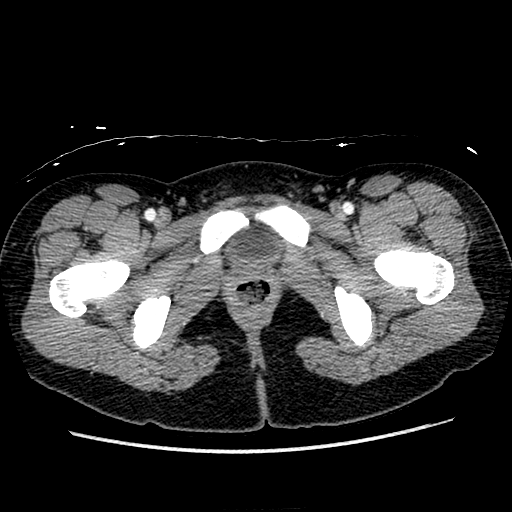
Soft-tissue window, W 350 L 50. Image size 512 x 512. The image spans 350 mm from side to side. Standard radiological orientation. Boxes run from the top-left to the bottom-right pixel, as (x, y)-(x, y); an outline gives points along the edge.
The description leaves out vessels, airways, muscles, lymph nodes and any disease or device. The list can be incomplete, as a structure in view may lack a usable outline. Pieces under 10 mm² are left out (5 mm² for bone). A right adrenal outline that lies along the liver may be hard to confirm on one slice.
Transverse CT slice, female, 15 years old, IV contrast given.
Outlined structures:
[{"structure": "urinary bladder", "location": ["(225, 225)-(283, 264)"], "area": "about 8.5 cm² on this slice"},
{"structure": "rectum", "location": ["(239, 306)-(264, 328)"], "area": "about 2.0 cm² on this slice"},
{"structure": "uterus and cervix", "location": ["(233, 278)-(271, 306)"], "area": "about 4.3 cm² on this slice"},
{"structure": "right proximal femur", "location": ["outline (105, 262) (122, 263) (128, 269) (127, 276) (116, 289) (108, 293) (82, 298) (79, 301) (85, 307) (85, 310) (77, 316) (68, 315) (52, 304) (49, 294) (54, 277) (74, 267)"], "area": "about 12.5 cm² on this slice"},
{"structure": "left proximal femur", "location": ["outline (388, 252) (417, 254) (427, 252) (445, 260) (452, 269) (453, 282) (451, 288) (440, 299) (431, 303) (423, 303) (417, 296) (420, 289) (417, 286) (393, 283) (378, 272) (375, 260) (381, 254)"], "area": "about 12.9 cm² on this slice"},
{"structure": "other bones", "location": ["(133, 295)-(170, 348)", "(200, 211)-(248, 253)", "outline (284, 205) (297, 212) (309, 226) (307, 241) (303, 246) (299, 246) (289, 242) (271, 225) (256, 216) (261, 212)", "(334, 287)-(372, 346)"]},
{"structure": "outer skin contour", "location": ["outline (245, 160) (277, 162) (323, 174) (341, 174) (370, 164) (417, 162) (442, 168) (465, 181) (484, 201) (510, 248) (510, 295) (491, 352) (481, 362) (455, 374) (434, 393) (416, 403) (370, 421) (333, 429) (319, 426) (303, 429) (268, 427) (243, 435) (181, 433) (148, 424) (118, 421) (41, 387) (30, 375) (20, 354) (1, 296) (1, 240) (22, 207) (46, 186) (78, 174) (119, 172) (169, 181) (213, 166)"]}]